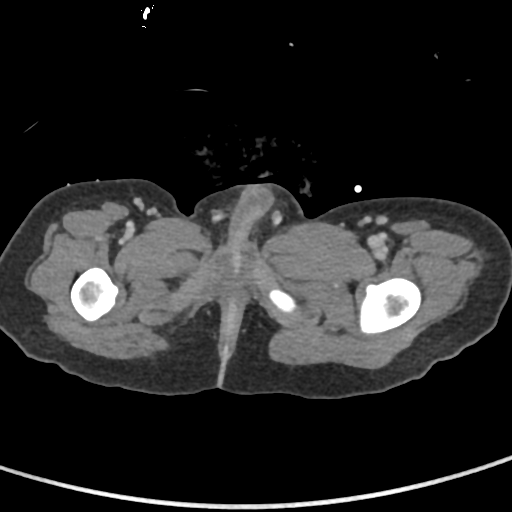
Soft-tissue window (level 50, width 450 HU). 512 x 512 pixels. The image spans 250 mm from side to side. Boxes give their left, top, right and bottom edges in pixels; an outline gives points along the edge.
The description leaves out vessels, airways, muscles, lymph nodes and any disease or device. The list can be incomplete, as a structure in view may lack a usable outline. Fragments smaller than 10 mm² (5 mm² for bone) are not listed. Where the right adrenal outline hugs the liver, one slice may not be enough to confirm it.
Axial CT, 3-year-old male, with contrast.
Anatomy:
[{"structure": "upper right femur", "location": ["left=70, top=267, right=118, bottom=321"]},
{"structure": "upper left femur", "location": ["outline (391, 278) (409, 280) (418, 288) (421, 294) (419, 307) (411, 317) (395, 327) (378, 332) (363, 332) (360, 328) (360, 310) (366, 294) (366, 288) (369, 285) (381, 284)"]},
{"structure": "remaining bones", "location": ["left=270, top=290, right=293, bottom=311"]},
{"structure": "body surface (skin)", "location": ["outline (116, 178) (133, 178) (156, 184) (175, 199) (178, 209) (185, 215) (191, 214) (207, 196) (239, 184) (278, 184) (294, 194) (309, 218) (368, 198) (421, 196) (457, 202) (481, 212) (510, 235) (510, 303) (492, 328) (466, 349) (412, 381) (367, 395) (316, 399) (276, 392) (242, 395) (214, 390) (186, 395) (156, 395) (93, 383) (27, 355) (1, 335) (0, 254) (1, 246) (47, 194) (69, 184)"]}]